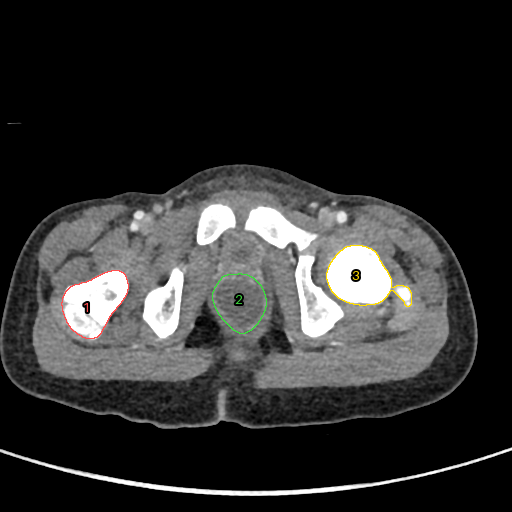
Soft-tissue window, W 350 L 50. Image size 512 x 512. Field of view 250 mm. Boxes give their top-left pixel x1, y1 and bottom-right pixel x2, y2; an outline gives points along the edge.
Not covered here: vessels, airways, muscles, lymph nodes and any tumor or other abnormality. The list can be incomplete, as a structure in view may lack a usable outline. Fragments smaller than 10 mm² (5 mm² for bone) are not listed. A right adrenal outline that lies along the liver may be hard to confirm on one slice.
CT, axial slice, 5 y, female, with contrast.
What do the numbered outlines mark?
1: right proximal femur
2: rectum
3: left proximal femur
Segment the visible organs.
| Organ or tissue | Where |
|---|---|
| Right proximal femur | outline [111, 270, 119, 270, 125, 274, 128, 283, 127, 293, 97, 337, 82, 337, 73, 331, 66, 322, 61, 305, 62, 297, 70, 286, 85, 282] |
| Rectum | x1=212 y1=273 x2=266 y2=333 |
| Urinary bladder | x1=228 y1=241 x2=255 y2=264 |
| Left proximal femur | outline [350, 245, 362, 245, 374, 250, 391, 278, 391, 286, 403, 285, 409, 288, 411, 304, 406, 306, 392, 290, 382, 301, 375, 304, 359, 305, 338, 298, 328, 285, 326, 272, 335, 255] |
| Other bones | x1=144 y1=269 x2=183 y2=337; x1=198 y1=204 x2=235 y2=243; outline [258, 207, 266, 207, 275, 210, 297, 228, 311, 234, 313, 238, 308, 245, 302, 249, 299, 248, 293, 241, 287, 243, 283, 247, 270, 243, 257, 232, 247, 228, 246, 226, 250, 213]; outline [302, 256, 310, 256, 313, 259, 310, 269, 311, 281, 335, 302, 342, 312, 341, 317, 328, 330, 317, 336, 308, 335, 302, 329, 300, 300, 296, 284, 296, 268] |
| Outer skin contour | outline [229, 164, 275, 168, 329, 190, 380, 198, 412, 211, 431, 224, 455, 254, 475, 312, 475, 356, 460, 385, 439, 401, 390, 417, 279, 429, 249, 429, 232, 424, 161, 429, 35, 399, 18, 389, 1, 372, 1, 301, 22, 247, 45, 217, 63, 206, 83, 200, 127, 192, 162, 191, 202, 170] |